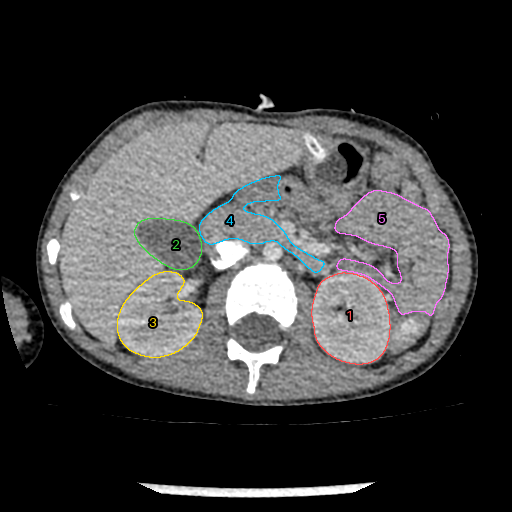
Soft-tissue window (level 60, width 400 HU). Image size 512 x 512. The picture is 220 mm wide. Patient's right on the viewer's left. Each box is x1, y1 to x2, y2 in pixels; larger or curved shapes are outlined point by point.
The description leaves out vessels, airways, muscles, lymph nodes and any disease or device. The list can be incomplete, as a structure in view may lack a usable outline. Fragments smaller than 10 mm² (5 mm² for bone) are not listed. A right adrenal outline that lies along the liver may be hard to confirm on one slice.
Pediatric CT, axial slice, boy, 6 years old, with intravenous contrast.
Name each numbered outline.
1: left kidney
2: gallbladder
3: right kidney
4: duodenum
5: small bowel
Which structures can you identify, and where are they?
Vertebral canal: x1=235 y1=313 x2=279 y2=352
Liver: outline [188, 122, 201, 122, 211, 127, 221, 123, 247, 123, 299, 129, 304, 133, 303, 153, 299, 161, 289, 167, 226, 191, 193, 220, 159, 216, 139, 219, 132, 228, 133, 238, 162, 267, 136, 285, 123, 300, 115, 317, 115, 342, 106, 343, 86, 329, 64, 293, 59, 269, 64, 226, 95, 172, 116, 151, 149, 130]
Gallbladder: outline [147, 218, 180, 220, 193, 226, 201, 241, 201, 254, 197, 262, 187, 269, 174, 269, 150, 255, 139, 244, 134, 235, 137, 223]
Stomach: outline [319, 137, 336, 137, 354, 142, 363, 150, 367, 160, 366, 169, 347, 207, 332, 220, 321, 220, 298, 210, 282, 197, 279, 188, 281, 180, 292, 175, 315, 196, 320, 196, 305, 172, 307, 148]
Duodenum: outline [275, 175, 280, 176, 277, 185, 280, 199, 254, 201, 243, 208, 248, 212, 272, 219, 295, 246, 323, 261, 323, 266, 317, 272, 312, 271, 295, 255, 273, 240, 249, 243, 241, 239, 229, 238, 209, 244, 200, 235, 199, 224, 209, 212, 227, 202, 243, 186]
Small bowel: outline [373, 190, 397, 194, 427, 209, 448, 239, 445, 288, 431, 315, 424, 311, 401, 314, 392, 295, 378, 283, 363, 274, 336, 266, 340, 259, 345, 258, 373, 266, 392, 283, 401, 279, 397, 254, 393, 249, 355, 235, 339, 233, 334, 228, 339, 218]
Large bowel: outline [377, 151, 386, 152, 392, 155, 408, 169, 410, 179, 419, 188, 421, 193, 421, 201, 419, 203, 405, 197, 399, 189, 384, 189, 372, 181, 372, 160, 374, 154]; x1=388 y1=313 x2=429 y2=355
Right kidney: outline [163, 271, 181, 275, 184, 282, 177, 297, 197, 305, 202, 318, 194, 337, 181, 349, 168, 355, 149, 357, 129, 350, 122, 343, 117, 332, 117, 318, 129, 295, 149, 277]
Left kidney: outline [342, 272, 370, 280, 382, 292, 387, 304, 390, 324, 387, 345, 377, 359, 368, 363, 355, 364, 336, 359, 319, 345, 314, 334, 311, 309, 317, 287, 325, 278]
Bone: x1=47 y1=240 x2=59 y2=262; x1=60 y1=304 x2=73 y2=326; outline [257, 264, 278, 266, 293, 286, 296, 312, 293, 320, 287, 326, 283, 326, 269, 314, 255, 311, 247, 313, 233, 322, 228, 320, 226, 299, 234, 278, 244, 269]; outline [230, 340, 235, 341, 244, 349, 252, 353, 260, 353, 275, 347, 280, 348, 278, 358, 274, 363, 264, 363, 259, 368, 259, 374, 255, 384, 255, 388, 252, 392, 248, 391, 247, 389, 250, 378, 248, 366, 244, 361, 240, 359, 232, 359, 228, 355, 228, 343]
Body surface (skin): outline [163, 100, 227, 102, 267, 115, 301, 114, 314, 108, 349, 110, 388, 122, 408, 134, 425, 151, 457, 195, 471, 227, 477, 252, 473, 298, 449, 348, 426, 371, 382, 393, 351, 401, 286, 407, 198, 399, 135, 385, 98, 368, 55, 337, 47, 339, 34, 351, 24, 351, 1, 306, 4, 302, 1, 288, 24, 287, 34, 279, 38, 235, 52, 195, 74, 161, 107, 126, 134, 108]